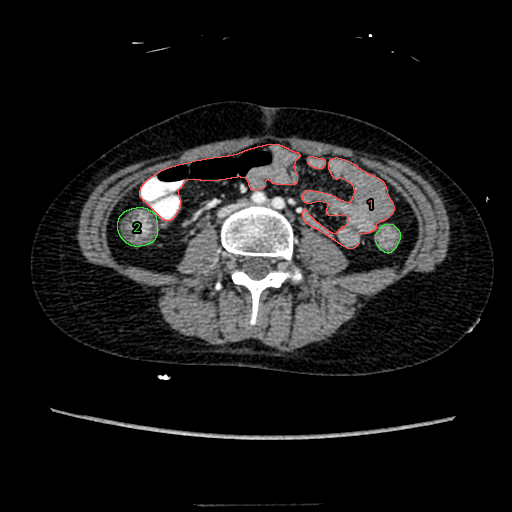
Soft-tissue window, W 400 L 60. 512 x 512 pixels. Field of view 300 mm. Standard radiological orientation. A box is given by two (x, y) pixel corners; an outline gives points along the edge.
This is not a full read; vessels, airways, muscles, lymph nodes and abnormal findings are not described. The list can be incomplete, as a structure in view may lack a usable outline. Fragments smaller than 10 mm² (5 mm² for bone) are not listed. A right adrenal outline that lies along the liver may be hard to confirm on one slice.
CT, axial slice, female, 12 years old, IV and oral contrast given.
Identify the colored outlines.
1: small intestine
2: large intestine
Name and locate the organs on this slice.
| Organ or tissue | Where |
|---|---|
| Large intestine | (117, 207)-(158, 246); (375, 224)-(400, 253) |
| Small intestine | outline (266, 144) (279, 144) (300, 154) (294, 164) (296, 183) (276, 184) (267, 179) (263, 188) (253, 190) (247, 180) (239, 176) (219, 180) (188, 179) (178, 190) (180, 206) (170, 220) (162, 219) (139, 196) (142, 184) (160, 170) (195, 160) (232, 155); outline (335, 157) (347, 160) (382, 180) (394, 206) (389, 217) (378, 222) (374, 230) (359, 235) (359, 243) (353, 248) (341, 245) (306, 223) (302, 217) (302, 211) (305, 209) (317, 222) (333, 233) (347, 223) (346, 215) (328, 215) (326, 202) (306, 203) (301, 196) (305, 190) (312, 190) (331, 194) (346, 202) (351, 200) (353, 186) (340, 177) (337, 179) (333, 177) (328, 169) (329, 160); (307, 156)-(325, 168) |
| Bones | outline (251, 206) (271, 209) (287, 221) (293, 236) (293, 247) (289, 257) (244, 255) (234, 253) (224, 247) (222, 244) (224, 223) (233, 214); outline (237, 272) (242, 272) (253, 280) (261, 280) (272, 272) (279, 272) (284, 274) (285, 276) (283, 281) (277, 287) (268, 286) (262, 290) (259, 296) (257, 304) (257, 313) (254, 322) (251, 321) (251, 292) (244, 285) (234, 282) (232, 276) |
| Skin surface | outline (229, 100) (263, 106) (315, 108) (358, 118) (394, 134) (438, 166) (473, 203) (491, 244) (493, 281) (475, 326) (452, 347) (428, 361) (397, 371) (356, 377) (303, 375) (225, 364) (169, 365) (139, 361) (99, 351) (61, 331) (40, 306) (30, 275) (34, 236) (52, 201) (77, 174) (129, 136) (191, 108) |